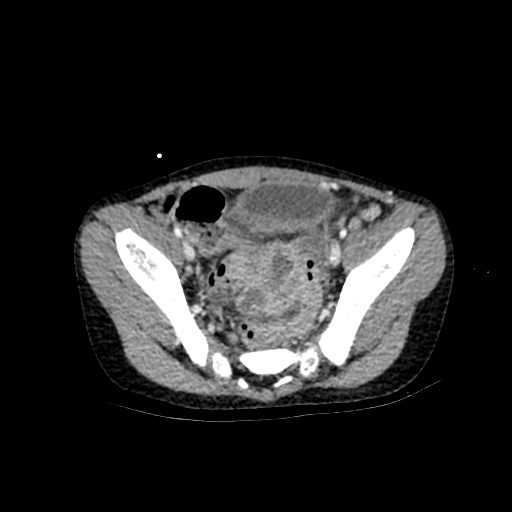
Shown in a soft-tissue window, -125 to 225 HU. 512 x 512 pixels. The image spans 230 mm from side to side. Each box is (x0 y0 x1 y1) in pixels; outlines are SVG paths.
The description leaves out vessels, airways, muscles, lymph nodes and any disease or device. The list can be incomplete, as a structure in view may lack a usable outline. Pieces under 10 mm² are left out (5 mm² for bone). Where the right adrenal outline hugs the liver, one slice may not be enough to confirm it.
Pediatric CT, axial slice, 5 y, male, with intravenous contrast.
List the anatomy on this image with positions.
- Large intestine: outline M192 184L213 186L224 194L227 201L223 217L225 232L217 246L208 254L198 251L179 227L157 213L159 204L165 197Z; outline M244 242H249L252 245L247 254L250 258H257L261 256L265 258L267 268L263 276L256 281L248 282L239 288L220 287L216 279L215 285L213 287H209L206 280L210 271L213 268L216 271L219 263Z; (219 241 230 251); outline M301 255L310 256L315 261L322 296L319 308L315 310L309 305L295 302L284 313L279 315H269L266 312L268 303L288 282L295 269L298 258Z
- Urinary bladder: outline M272 180H299L319 184L332 194L334 206L331 212L316 224L296 231H265L246 224L237 213L238 196L254 184Z
- Rectum: outline M304 308L311 309L314 312L315 317L310 328L298 336L282 339L260 347H251L246 345L238 335V325L244 319L265 321L284 320L293 317Z
- Skeleton: outline M128 228L158 250L174 267L189 312L206 339L208 351L204 365L191 358L169 318L123 264L116 246V234Z; (212 353 230 376); (238 379 247 388); outline M311 348H313L318 359L314 369L307 375L301 372L302 363L299 360L291 363L275 373H257L246 366L240 359L243 354L250 352L286 349L294 354L301 355Z; (275 376 291 386); outline M406 228H410L414 233L406 260L369 305L343 362L339 364L333 362L323 353L319 341L333 318L345 282L398 232Z
- Outer skin contour: outline M252 155L298 158L346 170L417 194L433 204L441 214L453 250L451 292L435 346L418 375L403 388L383 397L353 403L207 412L131 393L117 385L100 365L86 331L74 265L76 235L86 213L113 193L182 168L215 158Z